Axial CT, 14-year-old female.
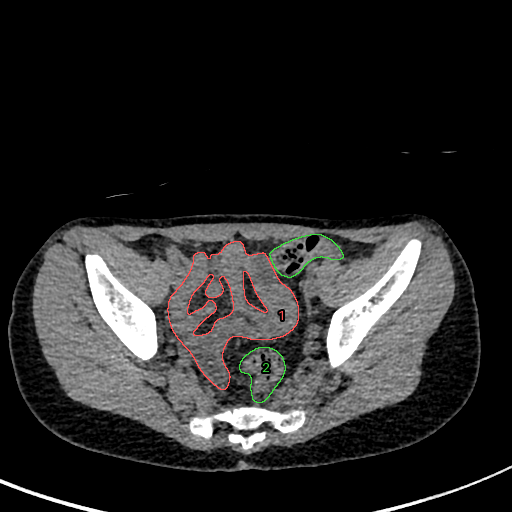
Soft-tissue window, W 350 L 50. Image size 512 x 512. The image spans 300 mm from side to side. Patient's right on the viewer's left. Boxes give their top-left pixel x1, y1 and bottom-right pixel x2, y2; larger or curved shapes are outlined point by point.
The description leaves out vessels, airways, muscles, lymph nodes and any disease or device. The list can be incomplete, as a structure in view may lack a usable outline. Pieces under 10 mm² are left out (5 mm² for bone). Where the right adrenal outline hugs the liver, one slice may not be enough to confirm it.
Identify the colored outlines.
1: small bowel
2: large bowel
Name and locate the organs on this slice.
- Small bowel: outline [233, 241, 240, 241, 249, 255, 265, 253, 277, 277, 297, 301, 298, 320, 292, 330, 280, 337, 231, 337, 222, 353, 229, 382, 225, 389, 220, 389, 203, 374, 173, 332, 167, 308, 170, 296, 191, 268, 193, 255, 204, 252, 209, 258] with a hole [244, 271, 266, 308, 265, 312, 245, 298] with a hole [210, 274, 213, 277, 205, 294, 208, 297, 220, 295, 223, 288, 219, 279, 223, 276, 230, 288, 233, 309, 217, 319, 210, 331, 195, 335, 193, 332, 215, 311, 216, 306, 208, 300, 189, 314, 187, 308, 193, 293]
- Large bowel: x1=239 y1=347 x2=285 y2=402; outline [310, 234, 321, 234, 331, 239, 341, 250, 343, 257, 340, 259, 330, 259, 321, 256, 316, 257, 309, 261, 295, 275, 291, 277, 281, 275, 274, 267, 269, 253, 285, 242]
- Bone: outline [88, 255, 99, 256, 110, 273, 152, 311, 156, 324, 157, 347, 151, 357, 142, 359, 137, 356, 101, 316, 94, 302, 88, 279, 85, 262]; x1=190 y1=418 x2=211 y2=437; outline [240, 408, 264, 409, 270, 412, 276, 412, 281, 415, 287, 415, 293, 411, 297, 411, 303, 413, 304, 419, 302, 424, 296, 429, 288, 432, 283, 432, 278, 429, 270, 420, 262, 421, 255, 427, 246, 426, 239, 428, 229, 421, 221, 420, 215, 417, 218, 414, 222, 414, 227, 411, 232, 413, 235, 409]; outline [263, 432, 265, 434, 264, 438, 260, 441, 255, 441, 251, 447, 246, 449, 242, 446, 240, 442, 232, 442, 229, 439, 229, 436, 231, 434, 240, 435, 247, 444, 248, 438, 256, 433]; outline [413, 239, 420, 243, 420, 250, 405, 289, 370, 327, 349, 357, 339, 365, 333, 366, 327, 348, 327, 335, 332, 316, 342, 306, 362, 295, 378, 282]
- Body surface (skin): outline [198, 214, 286, 214, 328, 219, 415, 214, 436, 222, 461, 254, 475, 293, 481, 351, 477, 378, 466, 402, 435, 432, 403, 449, 320, 467, 265, 473, 198, 473, 154, 467, 87, 451, 52, 433, 24, 401, 10, 358, 8, 326, 12, 299, 25, 267, 57, 229, 78, 218, 171, 218]